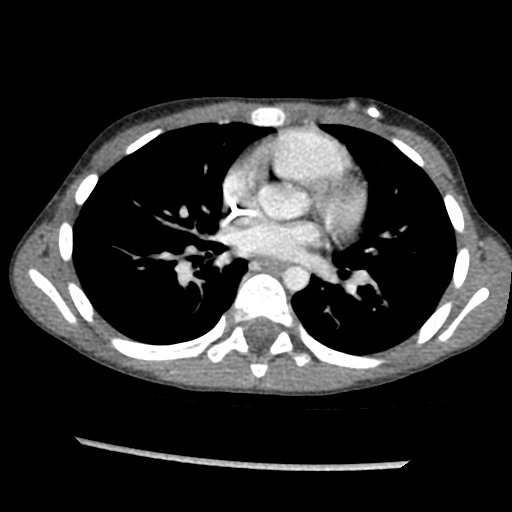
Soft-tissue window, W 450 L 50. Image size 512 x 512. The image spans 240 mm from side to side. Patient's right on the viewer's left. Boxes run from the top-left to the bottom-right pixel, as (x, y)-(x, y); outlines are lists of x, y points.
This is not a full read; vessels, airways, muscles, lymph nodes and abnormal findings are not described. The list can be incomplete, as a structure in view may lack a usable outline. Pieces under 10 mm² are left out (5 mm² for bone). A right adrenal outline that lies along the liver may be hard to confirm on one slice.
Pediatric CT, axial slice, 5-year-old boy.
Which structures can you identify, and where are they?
Right lung: outline (233, 120) (273, 130) (230, 169) (223, 182) (224, 214) (219, 222) (218, 238) (230, 255) (245, 259) (248, 266) (235, 299) (210, 330) (194, 339) (165, 345) (129, 339) (97, 314) (76, 278) (72, 266) (72, 225) (76, 212) (100, 175) (112, 163) (163, 132) (197, 122); area 65.2 cm². The heart is at outline (298, 127) (315, 128) (330, 135) (356, 163) (365, 184) (359, 230) (341, 247) (319, 256) (256, 258) (246, 255) (230, 243) (224, 229) (222, 191) (225, 180) (248, 150) (277, 132); area 33.8 cm². Vertebral canal: (245, 319)-(276, 348). The esophagus is at (264, 262)-(281, 275). Left lung at outline (326, 125) (350, 126) (375, 134) (416, 164) (437, 189) (455, 238) (451, 278) (431, 314) (404, 340) (371, 353) (349, 353) (322, 343) (308, 332) (292, 306) (293, 296) (305, 288) (313, 276) (340, 286) (352, 296) (360, 286) (374, 283) (365, 269) (349, 268) (343, 276) (333, 262) (333, 256) (356, 242) (363, 232) (369, 187) (353, 156) (342, 142) (323, 128); area 44.8 cm². Bone: outline (31, 269) (38, 272) (54, 287) (75, 318) (74, 322) (70, 322) (67, 320) (53, 300) (35, 284) (29, 273); (59, 223)-(71, 260); outline (70, 284) (74, 284) (79, 288) (88, 300) (92, 308) (91, 321) (87, 320) (76, 307) (69, 292); (75, 174)-(97, 203); outline (223, 316) (225, 318) (225, 325) (221, 335) (211, 341) (195, 356) (169, 360) (144, 360) (122, 353) (112, 343) (114, 339) (127, 340) (154, 346) (167, 346) (188, 342) (209, 332); outline (158, 129) (160, 131) (154, 137) (135, 150) (129, 153) (126, 152) (128, 146) (136, 140) (145, 134); outline (237, 327) (240, 327) (242, 329) (243, 337) (247, 345) (247, 350) (245, 352) (241, 352) (237, 349) (231, 349) (219, 361) (212, 361) (208, 357) (208, 351) (212, 347) (228, 339); (235, 274)-(291, 325); (251, 364)-(267, 377); (252, 108)-(284, 125); (270, 332)-(292, 354); (295, 355)-(308, 365); outline (300, 327) (310, 337) (327, 348) (351, 356) (374, 359) (380, 362) (373, 367) (355, 368) (340, 366) (323, 361) (304, 343) (301, 338); outline (395, 139) (403, 142) (415, 151) (421, 157) (423, 164) (418, 164) (404, 153) (394, 143) (393, 140); outline (447, 303) (450, 304) (450, 308) (443, 323) (430, 338) (419, 343) (418, 340) (420, 331) (424, 324) (439, 308); outline (483, 287) (486, 288) (488, 291) (487, 297) (473, 307) (460, 320) (448, 338) (443, 341) (439, 339) (439, 336) (450, 326) (461, 313) (473, 295); (444, 195)-(464, 231); (453, 249)-(469, 287). The body surface (skin) is at outline (216, 96) (366, 97) (393, 106) (432, 128) (453, 153) (477, 210) (510, 241) (510, 303) (496, 328) (475, 346) (388, 383) (327, 396) (282, 397) (194, 392) (137, 379) (90, 359) (39, 327) (22, 310) (12, 291) (12, 256) (27, 229) (84, 151) (107, 127) (132, 112) (173, 100).